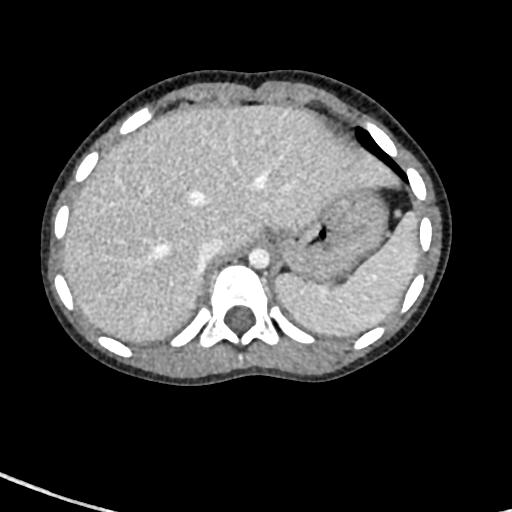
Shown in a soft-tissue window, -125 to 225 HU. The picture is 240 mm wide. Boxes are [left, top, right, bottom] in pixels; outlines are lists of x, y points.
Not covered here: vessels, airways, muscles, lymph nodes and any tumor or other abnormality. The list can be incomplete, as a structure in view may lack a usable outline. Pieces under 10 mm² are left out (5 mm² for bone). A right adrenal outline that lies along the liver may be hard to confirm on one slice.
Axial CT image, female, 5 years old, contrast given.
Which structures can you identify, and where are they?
Liver: outline 215,105 283,105 306,110 386,167 396,175 400,184 395,187 359,186 348,189 334,197 309,223 296,228 269,228 253,239 220,253 205,272 195,312 177,332 142,344 114,338 84,317 64,273 62,252 72,206 102,158 132,132 175,111; 98.7 cm². Spinal canal at [224, 305, 254, 334]. Spleen: outline 411,210 416,212 418,223 415,267 397,305 384,321 355,335 330,336 304,326 287,311 276,292 276,276 291,273 320,284 342,283 386,243; 18.4 cm². The stomach is at outline 362,189 378,192 387,205 388,226 383,243 336,282 314,281 290,269 277,248 276,234 310,225 339,196; 14.9 cm². Left lung: outline 359,131 365,131 370,136 371,139 389,157 389,159 395,166 394,168 362,144 358,136. Bones: [55, 206, 68, 237]; [55, 275, 72, 309]; [76, 152, 97, 181]; [99, 337, 131, 356]; [120, 108, 150, 133]; outline 230,266 244,267 257,276 267,299 266,312 277,335 277,341 270,344 259,337 253,337 244,344 241,339 256,323 256,317 250,307 234,304 226,310 223,322 235,334 238,339 236,342 223,337 209,346 202,345 200,339 208,326 207,320 187,342 179,346 172,345 172,340 194,320 203,308 211,316 213,315 211,298 216,279 225,268; outline 274,307 277,307 280,313 292,325 309,335 313,340 311,342 304,343 299,342 290,337 282,329 277,320 270,315 271,309; [355, 327, 383, 348]; [367, 123, 396, 156]; [402, 275, 423, 311]; [407, 168, 426, 199]; [420, 218, 431, 250]. Skin surface at outline 199,70 303,70 328,76 361,91 385,108 430,160 449,204 449,255 435,294 416,327 381,357 326,381 296,381 258,375 205,385 174,385 135,377 105,365 84,351 60,324 46,295 40,265 42,219 59,174 90,132 124,101 157,82.